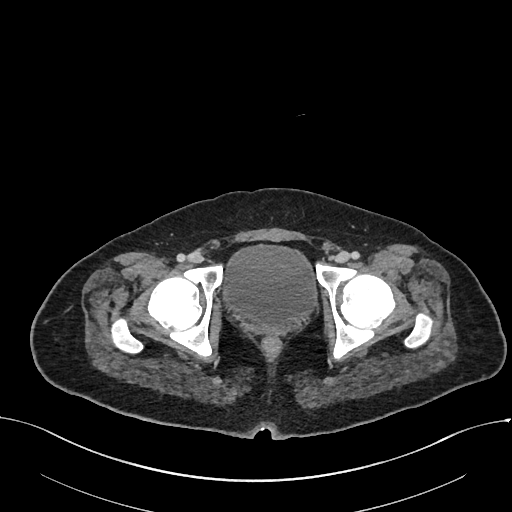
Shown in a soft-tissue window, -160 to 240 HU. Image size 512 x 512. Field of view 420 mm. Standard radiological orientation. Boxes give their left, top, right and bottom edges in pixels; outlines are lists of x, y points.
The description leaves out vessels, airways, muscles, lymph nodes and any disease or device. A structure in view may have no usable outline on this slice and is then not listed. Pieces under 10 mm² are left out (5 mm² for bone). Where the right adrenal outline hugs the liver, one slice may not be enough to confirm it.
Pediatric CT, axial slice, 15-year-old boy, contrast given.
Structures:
| Structure | Location |
|---|---|
| Head of the right femur | outline (119, 318) (123, 318) (126, 321) (129, 333) (142, 343) (143, 348) (140, 352) (134, 354) (127, 353) (118, 349) (115, 346) (111, 336) (111, 326); outline (173, 276) (185, 278) (197, 286) (199, 289) (199, 304) (202, 307) (202, 312) (198, 320) (190, 328) (182, 331) (170, 331) (166, 329) (147, 310) (153, 288) (160, 281) |
| Bladder | outline (255, 245) (292, 248) (309, 261) (314, 278) (315, 302) (301, 318) (285, 325) (264, 325) (236, 313) (226, 303) (223, 285) (227, 263) (238, 250) |
| Rectum | outline (267, 335) (274, 335) (282, 341) (281, 349) (278, 353) (274, 355) (266, 353) (262, 348) (261, 341) |
| Head of the left femur | outline (359, 274) (372, 274) (383, 280) (390, 286) (395, 300) (395, 307) (391, 313) (379, 326) (373, 329) (363, 329) (351, 324) (345, 319) (340, 310) (343, 287) (348, 281); outline (420, 312) (428, 315) (433, 321) (431, 335) (423, 344) (414, 349) (411, 349) (404, 344) (404, 340) (414, 328) (416, 315) |
| Remaining bones | outline (211, 266) (220, 266) (222, 277) (221, 282) (211, 294) (211, 310) (207, 325) (207, 337) (211, 352) (209, 355) (205, 356) (177, 342) (170, 336) (170, 334) (172, 332) (182, 332) (190, 329) (199, 320) (203, 312) (203, 307) (200, 304) (200, 289) (194, 282) (186, 278) (184, 273) (194, 268); outline (318, 264) (338, 268) (350, 268) (355, 271) (356, 274) (342, 287) (339, 310) (344, 319) (351, 325) (373, 332) (373, 335) (368, 340) (352, 348) (340, 357) (334, 356) (336, 324) (332, 313) (330, 295) (316, 276) (316, 266) |
| Body surface (skin) | outline (262, 188) (294, 188) (313, 192) (404, 222) (454, 254) (475, 275) (499, 319) (507, 345) (499, 370) (482, 381) (375, 421) (334, 433) (285, 439) (268, 433) (232, 437) (215, 431) (152, 423) (63, 391) (44, 378) (34, 362) (30, 331) (44, 299) (71, 266) (107, 242) (179, 208) (229, 192) |